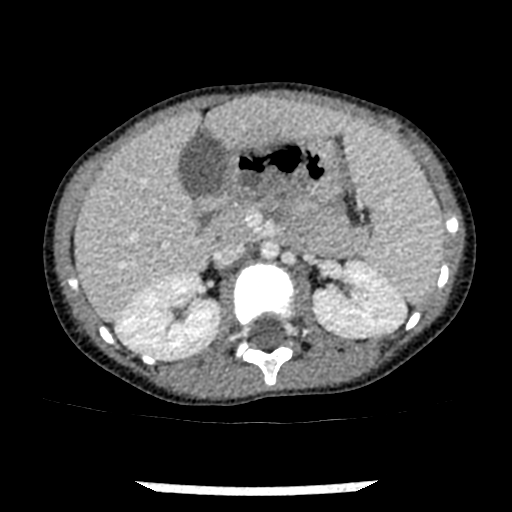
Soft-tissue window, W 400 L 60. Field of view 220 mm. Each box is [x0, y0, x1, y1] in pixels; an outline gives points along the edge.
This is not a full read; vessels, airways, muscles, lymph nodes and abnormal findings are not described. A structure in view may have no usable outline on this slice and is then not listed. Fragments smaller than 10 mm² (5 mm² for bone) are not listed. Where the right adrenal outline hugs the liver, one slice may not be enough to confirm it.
Transverse CT slice, girl, 5 years old, contrast-enhanced.
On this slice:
| Organ or tissue | Where |
|---|---|
| Vertebral canal | [251, 318, 283, 348] |
| Liver | outline 243,97 302,102 353,114 364,120 335,135 302,135 240,148 229,146 222,137 205,127 196,128 179,153 176,176 179,187 192,203 194,225 207,239 205,267 201,271 168,273 149,281 120,307 110,322 105,322 82,287 75,258 78,216 92,184 115,153 140,134 181,113 190,110 206,113; area 41.6 cm² |
| Gallbladder | outline 200,129 218,137 226,149 221,187 216,195 204,199 193,197 187,193 179,180 181,154 194,133; area 4.8 cm² |
| Spleen | outline 361,124 375,126 397,139 421,168 437,200 442,220 442,254 435,287 428,301 422,305 408,301 385,278 374,261 370,213 352,177 344,148 345,132; area 20.6 cm² |
| Stomach | outline 303,137 328,139 337,146 345,173 345,189 337,203 321,205 309,198 268,193 265,163 242,151; area 8.9 cm² |
| Pancreas | outline 249,202 253,203 253,207 243,214 243,220 251,232 250,238 247,241 236,241 215,251 210,251 210,241 206,234 207,229 224,210; [282, 199, 317, 214]; [307, 226, 371, 258]; area 6.9 cm² |
| Duodenum | [195, 208, 214, 229]; [224, 154, 266, 200]; area 3.5 cm² |
| Small bowel | outline 262,194 281,197 283,199 280,210 287,216 306,216 315,213 320,208 330,207 344,202 350,224 347,227 339,225 315,225 306,235 306,247 301,254 285,250 278,242 278,237 283,233 284,229 273,217 266,217 256,206 256,200; area 4.3 cm² |
| Right kidney | outline 177,274 194,274 201,280 196,292 183,305 168,307 168,316 174,322 181,323 201,301 214,299 220,307 214,339 196,353 174,360 162,360 129,349 114,330 121,310 131,298 153,282; area 11.6 cm² |
| Left kidney | outline 355,260 370,266 402,298 406,316 395,330 382,335 349,338 328,330 316,317 312,296 323,286 333,284 347,300 352,298 355,286 344,281 343,269 347,262; area 9.1 cm² |
| Bone | [100, 327, 113, 343]; outline 256,264 274,265 288,275 290,288 293,291 290,296 291,300 288,303 290,313 283,316 273,311 263,311 246,324 243,324 236,317 234,310 235,284 242,270; outline 244,342 247,344 249,348 257,349 267,354 271,353 279,347 287,347 292,351 291,357 279,367 275,376 275,382 273,384 269,385 266,383 264,379 264,373 259,366 254,363 246,361 241,355 238,356 236,354 239,346; [406, 312, 419, 329]; [437, 265, 448, 287]; [446, 217, 457, 232] |
| Body surface (skin) | outline 278,81 320,86 379,104 409,119 436,144 461,183 473,219 475,262 467,294 452,320 436,337 394,370 361,387 329,394 267,398 232,406 189,406 162,400 95,363 75,345 62,327 48,292 43,262 44,231 52,200 76,160 142,110 198,88 |